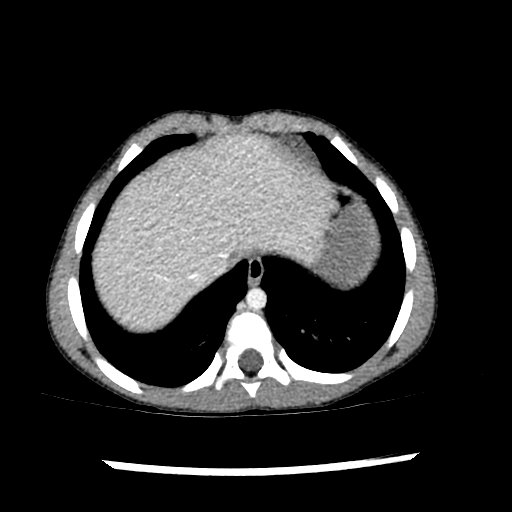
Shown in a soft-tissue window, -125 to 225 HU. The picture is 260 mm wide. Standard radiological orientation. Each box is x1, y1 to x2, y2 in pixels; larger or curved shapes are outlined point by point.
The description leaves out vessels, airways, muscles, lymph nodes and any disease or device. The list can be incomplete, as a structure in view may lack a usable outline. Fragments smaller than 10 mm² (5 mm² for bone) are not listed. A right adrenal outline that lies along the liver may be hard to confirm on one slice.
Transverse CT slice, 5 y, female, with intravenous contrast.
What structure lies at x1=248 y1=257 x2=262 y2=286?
Esophagus.
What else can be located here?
Vertebral canal: x1=239 y1=350 x2=262 y2=370
Right lung: outline [173, 134, 191, 135, 193, 141, 161, 155, 122, 187, 112, 201, 93, 244, 92, 252, 98, 252, 101, 258, 90, 262, 93, 288, 104, 311, 124, 331, 140, 335, 164, 329, 194, 297, 240, 262, 246, 263, 245, 294, 235, 305, 211, 362, 194, 379, 167, 387, 131, 377, 97, 348, 82, 306, 80, 262, 92, 218, 111, 183, 152, 141]
Left lung: outline [308, 133, 325, 138, 379, 193, 399, 234, 405, 266, 401, 303, 386, 339, 362, 363, 340, 372, 310, 369, 288, 355, 268, 322, 268, 296, 261, 285, 265, 271, 263, 260, 270, 257, 292, 263, 337, 292, 360, 288, 379, 262, 382, 233, 372, 208, 362, 194, 328, 175, 306, 138]
Liver: outline [224, 134, 269, 138, 288, 149, 333, 188, 338, 208, 329, 217, 321, 252, 313, 263, 307, 264, 285, 253, 256, 246, 232, 249, 225, 262, 214, 269, 215, 278, 193, 294, 166, 323, 148, 331, 136, 331, 112, 316, 94, 279, 94, 252, 110, 210, 122, 190, 135, 178, 180, 152]
Stomach: outline [338, 184, 354, 193, 363, 202, 375, 223, 379, 237, 377, 255, 372, 268, 360, 281, 347, 289, 334, 286, 312, 269, 326, 246, 332, 217, 340, 209, 340, 198, 336, 189]
Bone: outline [71, 278, 75, 279, 79, 289, 81, 308, 86, 330, 85, 337, 83, 337, 77, 330, 69, 309, 67, 299, 67, 288]; outline [90, 204, 93, 204, 91, 220, 81, 248, 77, 252, 75, 248, 75, 232, 77, 224, 86, 208]; outline [98, 359, 105, 361, 124, 375, 131, 378, 137, 384, 140, 392, 132, 392, 112, 381, 98, 366, 96, 361]; x1=118 y1=144 x2=141 y2=169; outline [217, 353, 221, 360, 221, 364, 215, 374, 213, 381, 209, 385, 205, 385, 195, 390, 185, 391, 184, 388, 199, 377, 209, 367]; outline [245, 312, 256, 314, 263, 320, 270, 334, 273, 358, 285, 372, 287, 369, 279, 356, 281, 350, 294, 363, 303, 368, 328, 374, 346, 374, 350, 377, 333, 384, 298, 380, 289, 372, 287, 373, 289, 381, 286, 384, 271, 376, 261, 378, 258, 373, 264, 363, 263, 357, 255, 348, 247, 347, 238, 355, 237, 359, 243, 377, 227, 378, 222, 381, 218, 389, 216, 383, 224, 372, 227, 363, 226, 354, 232, 345, 228, 339, 232, 321, 236, 316]; x1=242 y1=382 x2=259 y2=396; x1=332 y1=136 x2=356 y2=163; x1=376 y1=178 x2=397 y2=211; outline [410, 291, 412, 294, 412, 308, 408, 320, 399, 337, 391, 345, 389, 345, 390, 336, 402, 306, 402, 303, 406, 294]; outline [403, 228, 408, 229, 411, 233, 416, 248, 416, 260, 411, 270, 406, 264, 404, 251, 402, 247, 401, 231]
Body surface (skin): outline [271, 109, 302, 112, 335, 126, 374, 158, 401, 189, 421, 226, 435, 274, 436, 317, 426, 343, 407, 363, 359, 392, 336, 403, 311, 409, 182, 415, 128, 401, 92, 381, 59, 351, 46, 317, 46, 286, 51, 263, 82, 192, 130, 135, 159, 116, 181, 110, 244, 114]